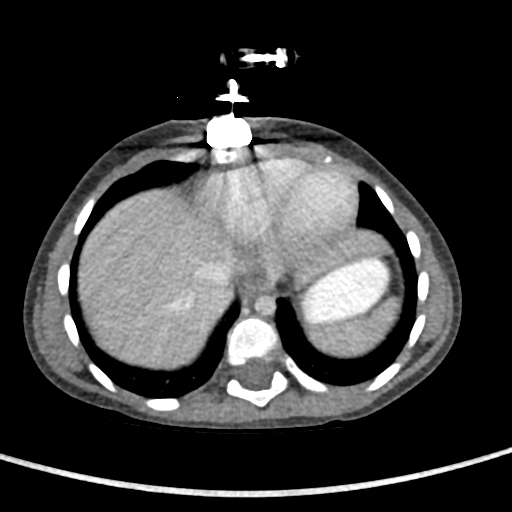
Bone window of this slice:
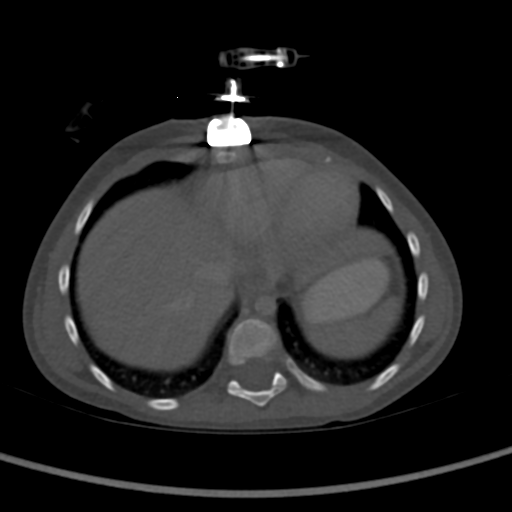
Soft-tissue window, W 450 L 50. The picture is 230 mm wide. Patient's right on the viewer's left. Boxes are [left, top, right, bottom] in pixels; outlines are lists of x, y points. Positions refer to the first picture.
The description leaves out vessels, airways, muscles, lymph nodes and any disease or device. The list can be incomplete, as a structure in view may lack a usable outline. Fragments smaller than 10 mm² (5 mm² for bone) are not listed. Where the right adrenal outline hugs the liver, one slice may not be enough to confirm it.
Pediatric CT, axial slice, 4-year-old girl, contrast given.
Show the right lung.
Outline 155,162 173,162 188,166 191,170 182,177 174,177 158,183 140,187 116,199 100,213 86,230 88,221 97,204 117,182 136,175.
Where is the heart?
Outline 279,156 326,164 351,174 356,183 355,218 348,229 309,252 285,273 274,278 262,278 243,272 236,236 194,196 191,186 195,177 203,172.
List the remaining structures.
Spinal canal: [240, 361, 270, 390]
Left lung: outline 363,184 375,193 405,239 415,275 412,320 406,337 393,358 381,370 373,374 368,372 368,361 393,340 395,334 402,328 408,305 408,286 402,258 396,246 383,232 359,221 362,201 360,187
Esophagus: [245, 279, 263, 296]
Liver: outline 160,189 183,194 201,206 228,231 238,252 238,275 231,301 198,355 174,369 136,365 106,353 91,331 79,291 80,259 94,229 122,201 142,192; outline 354,230 368,230 377,234 387,243 390,250 356,254 333,265 307,283 301,286 296,284 296,270 303,260 338,236
Spleen: outline 393,301 399,303 399,309 393,323 383,337 365,352 352,355 332,353 320,347 310,337 310,331 315,327 333,326 360,320 372,314 386,302
Stomach: outline 365,256 382,258 389,270 387,289 378,303 354,319 306,325 299,311 299,302 306,288 335,268
Bones: [58, 264, 69, 294]; [64, 315, 78, 345]; [74, 199, 93, 234]; [90, 364, 114, 390]; [147, 399, 178, 410]; [214, 148, 241, 163]; outline 276,372 279,372 285,378 285,387 261,406 236,395 232,395 227,391 228,383 231,380 235,380 242,388 247,390 268,390 272,386 272,380; [229, 318, 276, 364]; outline 288,358 300,371 323,385 325,387 325,390 316,391 309,389 303,385 288,368 286,363 286,360; [368, 363, 399, 390]; [376, 186, 393, 212]; [407, 231, 420, 257]; [409, 315, 425, 345]; [418, 272, 428, 300]
Skin surface: outline 226,112 302,120 346,136 370,153 409,191 443,237 455,264 461,292 461,312 455,338 440,363 423,380 384,407 355,419 308,428 255,432 186,431 136,419 73,397 50,381 35,362 26,341 23,322 28,278 44,236 82,177 114,145 141,130 163,122 198,119